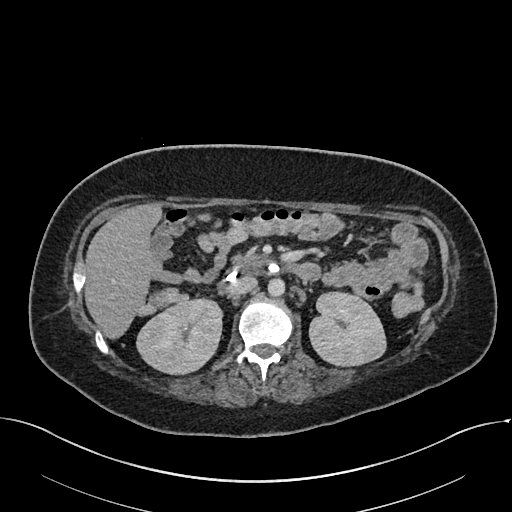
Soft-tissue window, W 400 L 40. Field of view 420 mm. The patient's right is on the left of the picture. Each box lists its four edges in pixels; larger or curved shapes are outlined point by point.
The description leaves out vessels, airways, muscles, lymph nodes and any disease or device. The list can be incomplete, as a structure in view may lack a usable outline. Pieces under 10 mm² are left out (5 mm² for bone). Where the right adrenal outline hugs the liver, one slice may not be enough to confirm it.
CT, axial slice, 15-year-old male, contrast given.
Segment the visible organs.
Liver at outline (150, 203) (161, 207) (161, 215) (149, 234) (148, 290) (126, 329) (118, 337) (109, 338) (86, 304) (88, 248) (95, 234) (116, 215). Right kidney at outline (198, 298) (217, 303) (223, 315) (221, 336) (212, 356) (199, 369) (184, 375) (168, 374) (148, 365) (136, 348) (136, 339) (142, 327) (170, 306). Large intestine: outline (167, 286) (172, 286) (179, 290) (180, 293) (186, 293) (189, 295) (186, 299) (176, 301) (149, 315) (137, 315) (141, 304) (151, 291); outline (266, 208) (285, 208) (292, 211) (302, 210) (304, 211) (305, 216) (303, 219) (299, 221) (261, 221) (254, 225) (244, 227) (235, 227) (231, 225) (228, 221) (230, 214) (234, 211) (238, 210) (243, 212) (245, 217) (249, 219) (256, 216); left=321, top=213, right=337, bottom=221; left=391, top=291, right=424, bottom=318. The small intestine is at outline (178, 207) (188, 208) (191, 214) (210, 212) (212, 219) (209, 222) (198, 221) (193, 227) (188, 227) (185, 233) (172, 239) (170, 248) (174, 255) (161, 266) (177, 273) (194, 266) (202, 275) (214, 266) (218, 247) (211, 253) (206, 253) (199, 247) (195, 237) (202, 232) (209, 232) (220, 216) (220, 229) (223, 232) (229, 226) (233, 229) (246, 229) (260, 223) (298, 223) (308, 213) (317, 213) (321, 224) (337, 219) (346, 223) (326, 241) (300, 239) (293, 233) (283, 236) (252, 235) (231, 246) (220, 275) (211, 283) (183, 281) (170, 284) (152, 281) (152, 231) (163, 213); outline (400, 222) (416, 226) (429, 247) (426, 264) (410, 287) (395, 289) (369, 301) (351, 291) (328, 289) (321, 278) (308, 280) (297, 274) (302, 263) (314, 263) (320, 268) (320, 272) (325, 274) (335, 266) (382, 259) (392, 246) (392, 228). The duodenum is at outline (267, 262) (283, 262) (295, 264) (297, 266) (297, 271) (294, 273) (285, 273) (275, 276) (245, 276) (234, 281) (230, 285) (229, 290) (226, 294) (220, 295) (218, 293) (218, 286) (220, 281) (229, 268) (235, 266) (257, 265). The pancreas is at left=238, top=255, right=267, bottom=264. Spinal canal at left=253, top=343, right=274, bottom=358. The left kidney is at outline (328, 291) (354, 294) (373, 309) (383, 326) (386, 339) (385, 351) (379, 358) (360, 365) (341, 367) (325, 361) (318, 355) (309, 338) (309, 327) (311, 321) (320, 314) (316, 309) (316, 300). Spleen at left=413, top=280, right=424, bottom=295. Bones at left=74, top=274, right=84, bottom=290; left=96, top=333, right=107, bottom=351; outline (254, 303) (267, 303) (281, 309) (291, 324) (288, 337) (279, 345) (262, 342) (251, 345) (248, 348) (262, 359) (269, 358) (275, 353) (279, 355) (280, 358) (277, 362) (272, 361) (267, 366) (264, 379) (262, 378) (260, 366) (256, 362) (250, 362) (246, 356) (240, 362) (238, 361) (239, 355) (246, 349) (240, 333) (240, 320) (245, 309). The skin surface is at outline (182, 144) (262, 144) (350, 152) (402, 164) (443, 186) (461, 203) (475, 224) (493, 275) (497, 319) (493, 338) (483, 356) (452, 379) (386, 407) (329, 425) (268, 437) (160, 433) (91, 401) (55, 375) (42, 362) (32, 343) (28, 297) (44, 233) (64, 197) (99, 168) (135, 152).